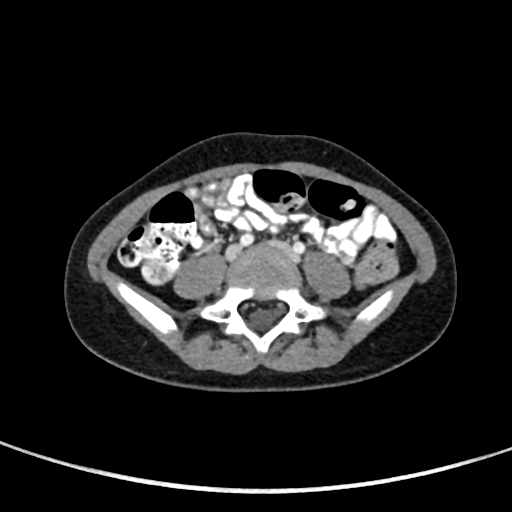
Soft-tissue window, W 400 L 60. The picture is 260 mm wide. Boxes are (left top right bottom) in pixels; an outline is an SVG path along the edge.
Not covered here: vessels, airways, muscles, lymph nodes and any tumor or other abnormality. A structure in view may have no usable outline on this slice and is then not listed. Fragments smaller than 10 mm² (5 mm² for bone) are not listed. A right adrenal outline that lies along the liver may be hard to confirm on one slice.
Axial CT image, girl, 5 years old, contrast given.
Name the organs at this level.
Small intestine and large intestine.
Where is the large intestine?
Outline M173 190L183 192L193 201L196 230L179 252L178 267L171 279L162 284L152 285L143 279L138 266L125 267L119 261L116 252L124 236L146 219L150 207L161 196Z; outline M259 167L293 170L301 175L306 184L316 177L347 183L365 196V209L360 216L344 222L320 215L307 205L290 213L276 211L271 205L258 198L252 188V174Z; outline M378 239H387L394 244L398 270L394 276L381 283L363 289H356L353 281L356 264L369 246Z; about 26.9 cm² on this slice.
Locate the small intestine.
Outline M246 173L250 176L253 194L276 214L315 216L328 228L360 218L373 204L389 219L396 239L373 236L358 251L352 264H344L336 255L324 252L309 233L300 232L291 221L280 232L270 234L265 230L240 231L231 223L216 218L213 220L217 228L214 234L206 237L200 248L193 249L190 242L199 228L196 202L184 189Z; about 17.9 cm² on this slice.
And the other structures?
- Skeleton: outline M121 283L167 314L175 324V329H171L164 333L156 328L121 295L118 289V285Z; outline M231 287L251 288L253 290L249 297L237 304L236 311L245 326L259 338L275 327L290 310L289 304L276 295L279 290L296 289L308 304L320 308L323 315L309 321H300L297 324L298 331L296 333L282 331L269 343L267 350L263 352L258 350L245 334L227 333L228 324L226 322L209 319L201 314L206 307L222 299Z; outline M389 291L391 292L390 299L374 317L369 320L358 318L359 314L363 310Z
- Outer skin contour: outline M232 132L309 135L339 144L373 165L429 211L449 240L456 270V296L451 318L429 348L384 375L353 385L305 392L235 394L186 390L149 381L104 361L79 340L66 312L64 277L72 243L82 225L107 200L170 156L200 140Z